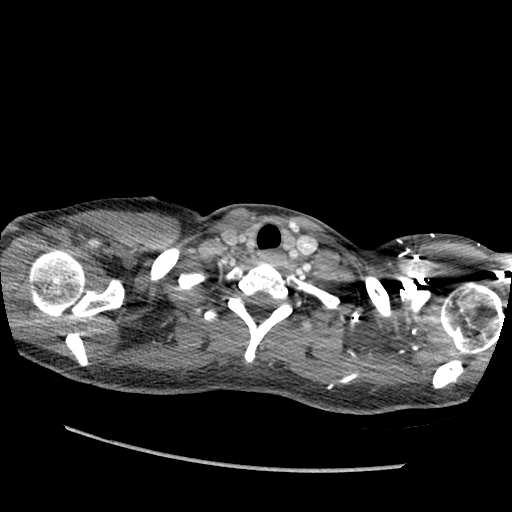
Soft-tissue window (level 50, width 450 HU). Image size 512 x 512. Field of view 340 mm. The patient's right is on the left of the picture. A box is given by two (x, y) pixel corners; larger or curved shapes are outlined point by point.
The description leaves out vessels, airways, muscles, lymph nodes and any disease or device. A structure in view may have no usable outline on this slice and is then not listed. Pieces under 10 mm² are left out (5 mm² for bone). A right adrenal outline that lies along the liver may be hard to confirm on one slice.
CT, axial slice, 16 y, female, contrast-enhanced.
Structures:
Spinal canal: outline (258, 292) (263, 292) (267, 294) (273, 301) (273, 309) (271, 313) (264, 318) (254, 317) (249, 313) (246, 308) (246, 302) (248, 298) (251, 295)
Esophagus: outline (271, 250) (282, 251) (285, 253) (286, 257) (278, 261) (258, 259) (256, 254) (259, 251)
Skeleton: outline (55, 250) (65, 252) (75, 260) (80, 265) (84, 278) (82, 291) (78, 297) (64, 308) (58, 316) (47, 314) (36, 305) (30, 285) (30, 271) (33, 264) (44, 254); outline (70, 333) (79, 334) (79, 338) (84, 346) (84, 351) (87, 359) (87, 363) (85, 365) (82, 365) (78, 361) (66, 343) (66, 338); outline (112, 280) (117, 280) (124, 291) (122, 302) (118, 307) (99, 311) (93, 314) (91, 318) (88, 316) (80, 318) (69, 317) (74, 314) (72, 309) (81, 300) (87, 291) (93, 291) (100, 294) (106, 290); outline (172, 248) (175, 248) (178, 251) (178, 258) (176, 262) (162, 277) (153, 280) (151, 278) (151, 269) (154, 261) (163, 252); outline (194, 273) (202, 275) (203, 279) (198, 283) (194, 284) (189, 289) (177, 288) (180, 286) (178, 280) (182, 274) (188, 275); (204, 311)-(214, 320); outline (261, 262) (272, 264) (272, 267) (280, 275) (284, 281) (283, 285) (287, 289) (287, 294) (285, 297) (275, 298) (263, 289) (258, 289) (253, 293) (247, 295) (238, 285) (238, 283) (242, 279) (240, 276) (235, 274) (231, 278) (227, 277) (227, 275) (235, 267) (241, 270) (242, 276) (245, 276) (251, 269) (256, 267); outline (230, 298) (240, 299) (246, 312) (252, 319) (256, 327) (258, 327) (264, 322) (281, 305) (287, 304) (291, 308) (291, 312) (286, 317) (274, 324) (265, 333) (256, 346) (254, 351) (254, 357) (251, 361) (248, 361) (245, 358) (245, 353) (250, 340) (249, 328) (242, 318) (228, 306); outline (292, 275) (297, 279) (302, 278) (302, 282) (310, 284) (336, 297) (339, 300) (339, 302) (334, 308) (329, 308) (313, 293) (298, 288) (298, 285) (292, 279) (288, 281) (287, 278); outline (367, 277) (375, 278) (388, 295) (390, 310) (390, 314) (388, 316) (382, 315) (371, 300) (366, 288); outline (417, 290) (429, 292) (429, 297) (417, 311) (414, 311) (411, 308) (412, 296) (414, 292); outline (452, 360) (458, 360) (461, 363) (460, 364) (462, 372) (454, 381) (451, 381) (441, 387) (435, 387) (433, 383) (433, 377) (436, 370) (440, 366); outline (470, 283) (485, 286) (496, 294) (502, 303) (502, 321) (496, 339) (489, 347) (470, 355) (461, 352) (456, 347) (454, 340) (439, 321) (442, 307) (450, 294) (457, 288)
Outer skin contour: outline (136, 196) (151, 196) (202, 213) (234, 204) (281, 206) (316, 218) (365, 248) (402, 236) (439, 233) (462, 236) (493, 250) (510, 252) (511, 272) (505, 272) (511, 278) (510, 297) (487, 364) (469, 395) (455, 405) (353, 415) (252, 391) (203, 391) (176, 395) (124, 393) (72, 381) (33, 363) (18, 348) (1, 297) (1, 231) (16, 218) (32, 212) (92, 200)